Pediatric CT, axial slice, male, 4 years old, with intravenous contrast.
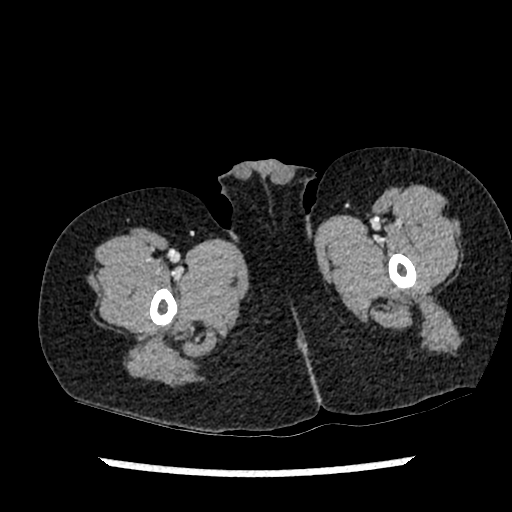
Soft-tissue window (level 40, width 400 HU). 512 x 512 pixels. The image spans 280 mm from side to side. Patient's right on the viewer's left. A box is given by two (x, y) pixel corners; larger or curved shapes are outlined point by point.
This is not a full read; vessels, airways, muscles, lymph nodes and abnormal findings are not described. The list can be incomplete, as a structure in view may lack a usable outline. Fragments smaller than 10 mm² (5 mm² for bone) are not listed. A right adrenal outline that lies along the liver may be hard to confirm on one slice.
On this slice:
| Structure | Location |
|---|---|
| Gonads (testes) | (234, 163)-(251, 180); (271, 165)-(294, 185) |
| Bones | (149, 288)-(177, 324); (388, 253)-(416, 288) |
| Skin surface | outline (382, 146) (426, 150) (458, 163) (484, 186) (510, 225) (510, 298) (491, 354) (473, 384) (392, 411) (357, 416) (323, 413) (278, 430) (213, 434) (157, 425) (109, 412) (81, 403) (64, 391) (42, 350) (38, 308) (50, 252) (64, 229) (77, 216) (120, 194) (169, 187) (192, 194) (217, 217) (223, 218) (228, 212) (228, 203) (222, 179) (238, 164) (276, 160) (320, 171) (345, 154) |